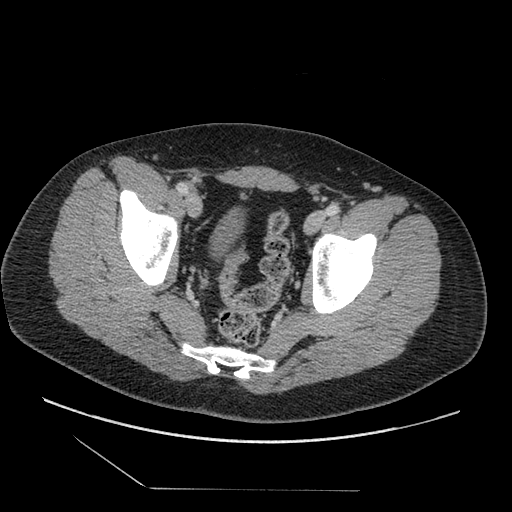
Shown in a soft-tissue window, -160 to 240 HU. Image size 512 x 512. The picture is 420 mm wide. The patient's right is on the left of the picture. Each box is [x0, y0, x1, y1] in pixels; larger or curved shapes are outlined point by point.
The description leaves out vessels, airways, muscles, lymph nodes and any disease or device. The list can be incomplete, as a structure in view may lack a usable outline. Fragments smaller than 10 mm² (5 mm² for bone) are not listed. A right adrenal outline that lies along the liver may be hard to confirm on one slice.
Transverse CT slice, male, 15 years old, IV and oral contrast given.
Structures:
Large bowel: outline 278,210 285,211 288,215 289,220 283,235 290,245 287,254 290,271 280,289 278,300 263,311 244,305 225,303 219,296 218,275 227,254 242,241 247,251 247,258 240,265 235,291 237,293 266,278 259,269 258,263 266,255 263,238 268,218
Bladder: outline 235,204 239,204 246,209 247,222 245,229 221,258 216,261 212,261 207,252 207,243 210,235 222,216
Rectum: outline 226,307 244,308 253,311 261,324 261,334 257,345 245,348 239,342 234,343 220,334 217,329 217,319 221,311
Bone: outline 124,190 132,191 147,210 171,217 176,223 177,238 174,250 165,276 158,284 147,284 131,266 123,249 120,237 122,229 120,195; outline 184,344 188,344 193,348 198,349 206,348 209,346 213,348 231,348 247,354 256,355 265,361 272,360 274,362 272,371 266,372 251,369 248,372 249,377 239,378 234,374 234,372 241,369 243,367 242,365 226,365 216,361 215,365 219,369 219,371 217,373 211,373 204,362 183,352 with a hole 191,351 198,353 208,352 212,353 213,355 208,360 204,357 191,354 with a hole 225,356 231,357 235,361 227,362 222,359 with a hole 250,359 260,359 264,362 266,361 268,363 268,366 263,368 250,366 248,361; outline 369,233 376,239 369,281 343,307 329,313 320,313 312,300 312,262 316,243 325,234 355,240
Body surface (skin): outline 216,122 263,124 325,136 382,162 425,186 450,205 471,237 485,283 485,331 471,360 420,391 380,407 306,423 243,423 169,409 127,397 23,343 10,325 1,291 0,265 22,216 45,184 73,158 98,146 143,134